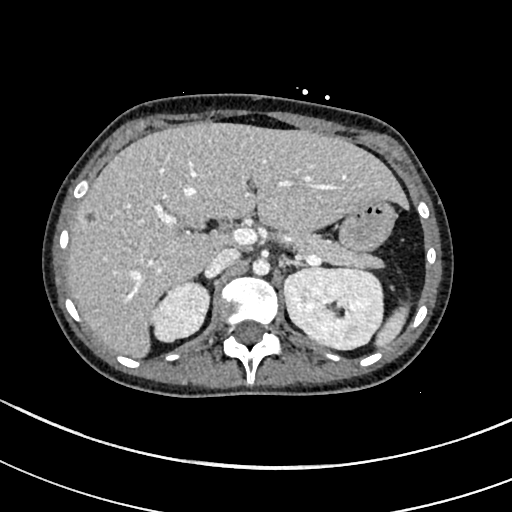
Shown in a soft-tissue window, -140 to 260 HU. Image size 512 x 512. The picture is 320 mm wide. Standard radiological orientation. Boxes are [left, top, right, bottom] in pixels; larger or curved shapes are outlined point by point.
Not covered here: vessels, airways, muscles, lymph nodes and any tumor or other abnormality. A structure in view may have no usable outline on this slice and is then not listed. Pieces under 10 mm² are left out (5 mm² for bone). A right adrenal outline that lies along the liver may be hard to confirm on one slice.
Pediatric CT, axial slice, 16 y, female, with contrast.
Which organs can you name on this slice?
Liver, right kidney, spinal canal, pancreas, left adrenal gland, left kidney, stomach and spleen.
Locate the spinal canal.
At [235, 320, 263, 342].
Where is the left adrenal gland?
At [278, 254, 308, 267].
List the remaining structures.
Liver: outline 208,123 304,130 349,142 378,158 389,169 409,209 391,199 379,199 360,205 312,231 270,227 260,221 256,206 241,217 206,219 198,230 200,233 228,235 230,242 201,271 169,287 159,296 147,317 147,354 142,358 122,355 92,331 68,290 67,255 74,215 95,178 126,147 156,131
Right kidney: outline 191,281 203,286 209,293 208,308 200,327 187,337 176,338 169,342 160,340 155,335 151,322 153,308 172,288
Pancreas: outline 275,230 314,234 332,240 348,250 367,253 377,257 383,262 384,267 360,268 328,263 317,254 297,252 277,243 269,235 271,231
Left kidney: outline 312,267 363,270 378,280 383,296 382,318 365,343 350,349 329,347 313,339 292,321 284,296 284,281 290,274
Stomach: [338, 202, 395, 251]
Spleen: outline 404,304 408,305 407,313 397,335 388,344 382,347 377,347 374,341 380,328 385,321
Bones: [60, 230, 68, 248]; [66, 299, 79, 320]; [74, 181, 87, 197]; [117, 356, 139, 367]; [166, 354, 178, 360]; [222, 277, 277, 324]; outline 265,333 273,334 277,338 279,350 277,353 265,355 259,361 255,370 253,382 249,383 247,380 247,374 244,364 239,358 232,357 224,351 224,341 230,336 232,336 238,343 244,345 247,350 250,351 257,343 262,340 263,335; [360, 353, 381, 365]; [413, 306, 426, 326]; [418, 202, 428, 218]; [427, 248, 435, 263]
Skin surface: outline 226,92 264,94 367,114 395,130 421,163 437,191 449,225 453,279 445,310 433,334 417,355 392,377 364,389 325,395 171,397 134,389 109,379 78,354 60,328 44,287 42,244 52,204 72,167 109,124 139,104 170,96